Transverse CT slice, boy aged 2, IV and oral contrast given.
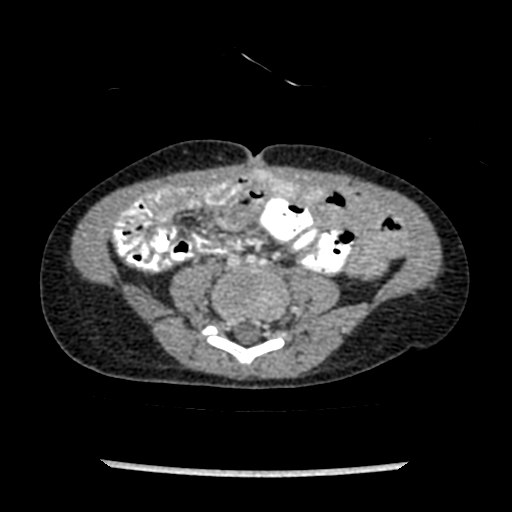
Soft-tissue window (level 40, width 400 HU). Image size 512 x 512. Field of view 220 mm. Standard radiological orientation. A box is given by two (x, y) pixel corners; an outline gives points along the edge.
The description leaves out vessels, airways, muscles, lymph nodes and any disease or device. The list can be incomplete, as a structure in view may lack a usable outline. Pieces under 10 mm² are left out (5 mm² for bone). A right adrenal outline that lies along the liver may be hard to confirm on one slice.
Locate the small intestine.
Outline (248, 171) (324, 182) (368, 196) (394, 214) (409, 231) (407, 255) (387, 270) (351, 276) (344, 270) (358, 238) (356, 229) (326, 223) (316, 216) (309, 204) (291, 196) (272, 194) (260, 202) (253, 222) (239, 230) (222, 228) (213, 214) (202, 208) (180, 209) (172, 217) (178, 224) (205, 238) (246, 236) (260, 239) (263, 244) (257, 249) (199, 254) (158, 272) (132, 267) (117, 256) (111, 240) (113, 226) (122, 212) (137, 200) (166, 186) (224, 178).
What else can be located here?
Large intestine: outline (271, 198) (285, 198) (305, 204) (309, 207) (314, 220) (322, 227) (353, 230) (355, 242) (340, 272) (330, 275) (303, 265) (258, 221) (263, 205)
Bones: outline (208, 326) (213, 326) (217, 330) (217, 336) (222, 337) (245, 349) (258, 346) (271, 339) (275, 339) (278, 337) (280, 337) (284, 343) (280, 348) (273, 349) (258, 355) (249, 363) (243, 363) (232, 353) (212, 345) (207, 340) (208, 336) (202, 332)
Skin surface: outline (198, 139) (224, 140) (251, 148) (278, 144) (332, 148) (417, 187) (450, 220) (467, 259) (467, 298) (455, 325) (439, 341) (356, 375) (295, 388) (231, 389) (131, 381) (98, 373) (74, 360) (54, 338) (42, 310) (40, 267) (52, 229) (73, 203) (115, 172) (166, 146)